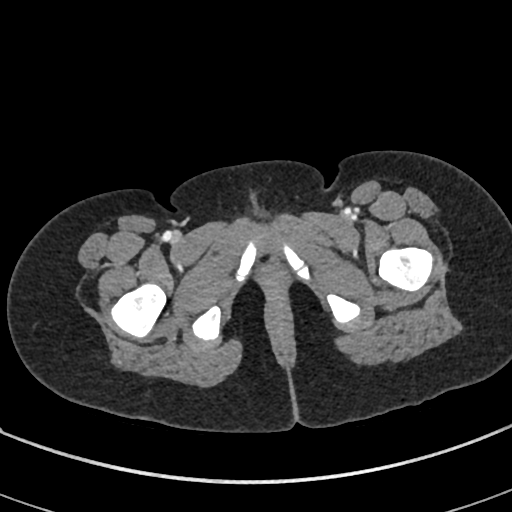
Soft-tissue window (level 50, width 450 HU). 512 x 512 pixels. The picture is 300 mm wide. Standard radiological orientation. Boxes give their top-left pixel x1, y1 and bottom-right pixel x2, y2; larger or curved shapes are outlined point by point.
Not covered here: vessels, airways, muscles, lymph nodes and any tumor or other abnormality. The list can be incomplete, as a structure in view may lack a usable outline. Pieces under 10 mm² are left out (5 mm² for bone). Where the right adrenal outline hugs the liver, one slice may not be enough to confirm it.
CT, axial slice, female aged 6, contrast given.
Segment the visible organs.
Upper right femur at x1=111 y1=284 x2=166 y2=337. Upper left femur: x1=378 y1=247 x2=432 y2=291. Remaining bones at x1=192 y1=306 x2=220 y2=340; outline [251, 242, 255, 248, 255, 257, 253, 263, 243, 279, 238, 280, 236, 277, 238, 275, 237, 272, 240, 266, 242, 255]; outline [285, 246, 292, 250, 303, 262, 302, 266, 306, 267, 308, 270, 308, 278, 306, 279, 300, 276, 297, 272, 298, 271, 292, 267, 284, 252]; x1=327 y1=294 x2=359 y2=322. The body surface (skin) is at outline [377, 150, 426, 154, 455, 166, 482, 186, 510, 217, 511, 361, 510, 365, 483, 381, 419, 405, 344, 425, 294, 427, 257, 436, 213, 435, 118, 417, 67, 401, 40, 383, 18, 355, 6, 315, 12, 272, 31, 239, 54, 216, 72, 204, 120, 189, 140, 189, 165, 199, 198, 174, 256, 161, 301, 162, 327, 175, 348, 157].